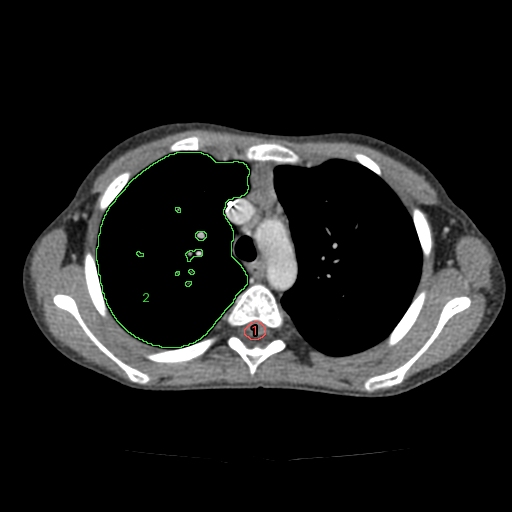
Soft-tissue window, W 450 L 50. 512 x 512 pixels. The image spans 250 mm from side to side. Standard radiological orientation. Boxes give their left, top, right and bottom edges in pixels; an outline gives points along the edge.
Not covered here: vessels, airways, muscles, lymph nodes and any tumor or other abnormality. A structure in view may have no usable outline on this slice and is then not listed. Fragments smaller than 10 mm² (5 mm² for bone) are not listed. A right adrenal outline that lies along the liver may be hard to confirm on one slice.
Transverse CT slice, 8-year-old girl, with intravenous contrast.
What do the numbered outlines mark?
1: vertebral canal
2: right lung
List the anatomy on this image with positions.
- Vertebral canal: left=244, top=321, right=265, bottom=339
- Right lung: outline (176, 152) (201, 152) (216, 162) (243, 162) (249, 169) (247, 192) (229, 199) (223, 210) (233, 230) (231, 255) (245, 271) (247, 284) (200, 339) (181, 347) (161, 347) (135, 337) (112, 314) (102, 292) (96, 248) (102, 220) (116, 197) (143, 170) with a hole (196, 249) (200, 249) (202, 254) (188, 261) (185, 254)
- Left lung: outline (330, 160) (353, 162) (378, 176) (411, 219) (421, 249) (419, 279) (399, 320) (380, 341) (346, 355) (329, 355) (306, 340) (281, 301) (298, 278) (298, 258) (290, 220) (274, 186) (274, 169) (278, 166) (315, 168)
- Esophagus: left=247, top=259, right=265, bottom=281
- Bone: outline (58, 294) (67, 295) (75, 302) (78, 313) (85, 326) (114, 357) (127, 366) (145, 374) (148, 379) (145, 382) (132, 380) (113, 359) (99, 348) (71, 313) (67, 310) (59, 308) (54, 303) (53, 298); outline (88, 256) (90, 256) (93, 260) (97, 274) (104, 307) (102, 314) (96, 309) (87, 288) (85, 262); left=100, top=174, right=128, bottom=207; outline (207, 340) (209, 340) (210, 343) (204, 351) (188, 360) (180, 362) (159, 362) (151, 357) (167, 351) (186, 348); left=172, top=137, right=198, bottom=150; outline (258, 284) (265, 287) (274, 298) (278, 314) (281, 319) (280, 323) (276, 326) (269, 326) (259, 319) (252, 319) (242, 324) (233, 324) (230, 322) (230, 315) (241, 297) (250, 288); outline (232, 337) (237, 338) (249, 350) (252, 350) (254, 348) (262, 350) (275, 340) (281, 340) (284, 344) (284, 347) (281, 350) (269, 355) (261, 361) (255, 367) (255, 370) (252, 373) (250, 371) (250, 367) (248, 364) (238, 352) (230, 346) (229, 340); outline (263, 144) (278, 145) (289, 150) (297, 157) (293, 161) (279, 161) (275, 159) (255, 159) (252, 157) (250, 158) (248, 156) (248, 152) (251, 147); left=356, top=154, right=379, bottom=173; outline (457, 297) (468, 298) (470, 300) (470, 304) (465, 309) (455, 313) (447, 320) (433, 341) (406, 370) (401, 381) (391, 385) (382, 386) (378, 389) (367, 389) (365, 384) (371, 378) (396, 370) (409, 361) (423, 347) (434, 332) (444, 306) (450, 300); outline (422, 294) (424, 297) (423, 302) (415, 321) (402, 338) (395, 343) (392, 343) (391, 338) (395, 328) (413, 302); outline (416, 210) (421, 213) (429, 229) (431, 246) (429, 252) (427, 253) (420, 242) (416, 226) (414, 223) (414, 212)
- Body surface (skin): outline (182, 122) (212, 123) (281, 135) (355, 133) (381, 140) (415, 158) (471, 219) (497, 256) (506, 292) (494, 321) (476, 345) (450, 369) (417, 387) (381, 397) (272, 388) (147, 390) (119, 383) (71, 360) (46, 338) (30, 311) (23, 280) (28, 253) (39, 235) (70, 201) (87, 174) (112, 148) (150, 128)